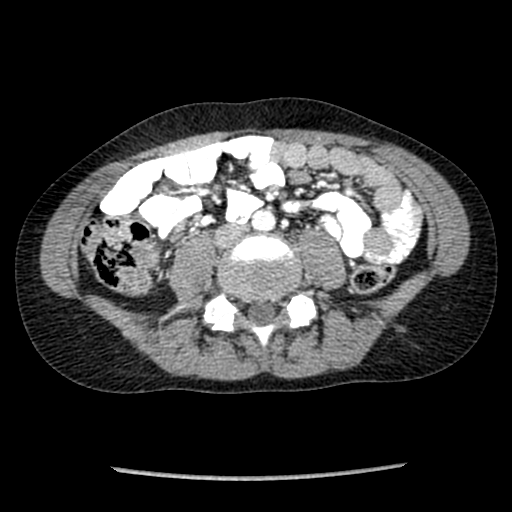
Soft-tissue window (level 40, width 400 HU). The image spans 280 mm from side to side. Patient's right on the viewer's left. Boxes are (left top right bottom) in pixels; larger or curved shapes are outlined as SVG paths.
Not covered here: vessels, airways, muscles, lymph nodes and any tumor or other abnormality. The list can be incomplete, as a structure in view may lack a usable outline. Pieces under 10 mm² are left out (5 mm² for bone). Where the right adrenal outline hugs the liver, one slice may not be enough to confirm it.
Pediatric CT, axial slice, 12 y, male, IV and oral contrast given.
Outlined structures:
[{"structure": "large intestine", "location": ["outline M106 216L132 217L145 223L153 231L158 261L151 268V289L144 295H127L103 284L95 276L82 252L81 239L86 222Z", "(349 264 396 293)"]},
{"structure": "small intestine", "location": ["outline M242 135L296 142L305 148L314 144H320L326 150L338 146L379 163L397 178L404 191L409 190L413 194L421 210L419 231L411 251L398 263L375 264L365 257H349L321 227L320 218L324 211L305 208L287 213L281 209L282 203L289 200H313L323 193L336 191L351 198L368 216L371 227L378 228L382 215L372 203L376 192L364 185L361 175L341 173L331 164L322 169H313L307 164L301 168L285 166V184H273L263 189H257L252 183L246 158L239 159L224 151L218 155L217 170L208 182L187 185L163 174L140 204L156 194L178 200L196 194L203 203L199 212L182 217L163 240L158 228L151 225L136 206L120 214H108L101 209L100 202L116 181L138 164Z", "(225 188 264 224)", "(288 170 310 184)"]},
{"structure": "bones", "location": ["(204 294 236 331)", "(231 235 292 263)", "(253 325 273 344)", "(287 294 315 327)"]},
{"structure": "skin surface", "location": ["outline M280 97L328 102L384 124L437 151L472 180L489 210L497 250L493 307L474 345L450 366L425 377L348 383L303 391L206 393L174 389L112 393L75 383L52 368L37 352L26 332L18 308L14 275L20 230L41 194L90 152L149 116L185 104Z"]}]